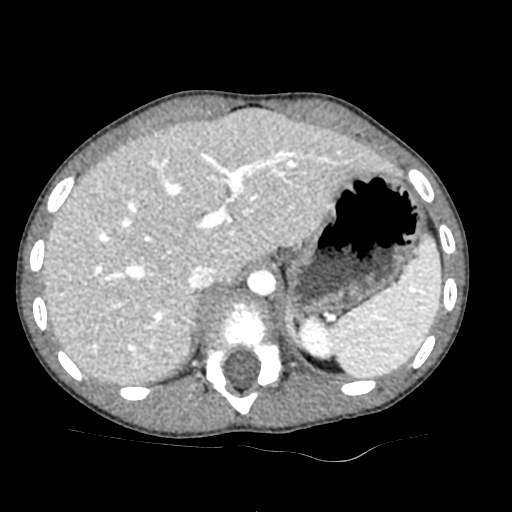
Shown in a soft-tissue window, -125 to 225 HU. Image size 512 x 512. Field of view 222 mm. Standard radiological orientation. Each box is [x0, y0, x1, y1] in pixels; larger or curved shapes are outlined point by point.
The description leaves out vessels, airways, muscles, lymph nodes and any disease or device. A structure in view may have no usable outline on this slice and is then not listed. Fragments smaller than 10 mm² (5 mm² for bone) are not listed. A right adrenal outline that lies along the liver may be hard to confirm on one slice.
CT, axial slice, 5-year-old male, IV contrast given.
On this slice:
The spinal canal is at outline 238,351 244,351 252,354 255,357 258,365 257,374 254,380 245,387 238,387 231,383 224,371 224,365 229,355. The liver is at outline 254,108 271,110 343,134 395,164 403,175 376,171 354,173 333,196 319,225 309,237 254,259 233,285 219,282 214,268 205,264 194,265 187,274 186,285 197,299 195,327 191,348 183,363 166,377 145,384 118,385 95,378 61,346 48,306 46,255 50,229 59,210 91,168 126,144 167,126 210,122 239,110. The spleen is at outline 426,232 435,243 440,267 439,297 427,334 416,350 392,371 373,377 350,374 334,355 330,329 344,314 400,279. Stomach at outline 361,172 383,174 405,182 421,204 425,228 399,274 391,282 348,309 302,311 292,299 286,270 317,232 340,189. The left adrenal gland is at [285, 294, 301, 347]. The left kidney is at outline 311,316 318,318 324,324 327,330 331,354 326,359 318,359 310,355 305,350 300,340 299,327 306,318. The bones are at [30, 240, 44, 270]; [33, 298, 47, 329]; [48, 177, 73, 211]; [58, 351, 82, 380]; [120, 386, 149, 400]; outline 211,351 223,352 219,366 226,382 224,387 228,393 237,398 246,397 252,393 256,394 246,413 242,413 236,409 227,398 214,387 214,384 206,377 207,361; outline 239,304 243,304 249,312 257,312 257,316 264,328 259,344 268,346 274,345 278,351 280,368 277,377 274,381 265,385 258,383 257,380 261,368 261,361 254,351 254,346 252,344 248,346 243,342 234,344 228,343 224,335 227,325 226,320 236,310 234,305; [342, 380, 374, 395]; [409, 170, 433, 201]; [412, 336, 434, 367]; [439, 225, 455, 253]; [443, 278, 456, 309]. The skin surface is at outline 187,90 250,94 314,92 334,96 361,109 395,134 438,176 455,206 467,243 467,298 459,329 445,356 405,397 368,415 298,431 171,439 132,431 102,417 66,392 42,366 24,332 15,293 18,249 36,200 62,162 93,134 150,101.